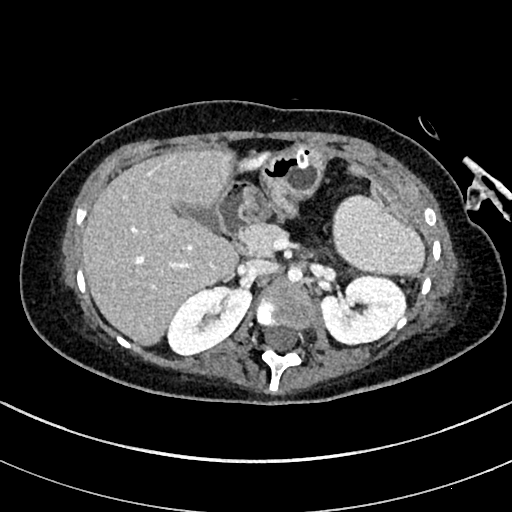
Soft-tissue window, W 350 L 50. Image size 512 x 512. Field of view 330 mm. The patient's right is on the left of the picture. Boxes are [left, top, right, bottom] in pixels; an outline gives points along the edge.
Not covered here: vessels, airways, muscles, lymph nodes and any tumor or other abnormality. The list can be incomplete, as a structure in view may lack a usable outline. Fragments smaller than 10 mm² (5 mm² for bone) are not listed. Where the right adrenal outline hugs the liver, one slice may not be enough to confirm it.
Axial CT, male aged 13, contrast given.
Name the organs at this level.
Liver, right kidney, gallbladder, duodenum, right adrenal gland, small intestine, pancreas, stomach, spinal canal, left kidney and spleen.
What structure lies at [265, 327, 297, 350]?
Spinal canal.
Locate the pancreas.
At [239, 224, 289, 257]; 4.6 cm².
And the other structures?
- Liver: outline 198,150 223,150 232,154 229,175 211,203 176,199 172,204 173,210 189,222 228,241 237,253 237,264 223,277 186,297 156,342 141,343 113,324 92,295 83,260 88,218 103,190 130,167 152,158; 82.6 cm²
- Right kidney: outline 216,287 249,291 251,301 245,314 233,331 215,345 188,355 177,353 172,349 168,339 168,329 172,319 189,298; 16.2 cm²
- Gallbladder: [175, 201, 221, 230]; 3.5 cm²
- Duodenum: [217, 181, 252, 235]; 5.0 cm²
- Right adrenal gland: [223, 273, 234, 282]
- Small intestine: outline 262,151 269,151 271,154 257,168 243,172 237,170 236,168 240,160; [348, 164, 367, 177]; 2.5 cm²
- Stomach: outline 296,143 311,146 324,160 323,173 316,189 299,201 298,213 289,219 281,219 272,212 262,220 246,217 242,212 245,192 251,188 258,188 263,193 260,185 263,167 271,158; 17.1 cm²
- Left kidney: outline 365,276 378,276 394,283 404,295 405,309 396,323 380,337 371,341 346,344 336,339 328,330 321,303 326,296 333,296 347,317 352,319 356,314 361,314 368,305 351,301 346,295 346,289 352,281; 16.0 cm²
- Spleen: outline 353,196 368,198 387,214 415,231 424,251 422,265 417,272 403,275 374,273 356,267 339,253 334,243 333,219 338,207; 21.7 cm²
- Bones: [77, 209, 85, 223]; [77, 271, 85, 291]; [117, 337, 129, 347]; [258, 302, 273, 324]; outline 267,350 271,350 278,356 282,357 289,353 295,353 300,359 300,362 297,365 289,365 282,371 279,376 277,389 275,390 270,389 270,384 272,380 272,370 270,366 262,358 262,355; [397, 318, 405, 328]; [422, 278, 430, 293]; [425, 208, 435, 225]; [433, 241, 440, 259]; [497, 183, 510, 196]
- Skin surface: outline 205,100 256,102 277,106 284,111 296,107 341,110 373,118 423,146 450,174 463,200 472,179 472,174 460,161 464,155 500,179 511,191 511,204 499,196 511,211 511,223 502,220 502,215 488,199 482,202 478,211 466,212 468,218 479,225 492,241 503,264 508,294 495,329 468,351 423,375 330,401 286,405 199,401 157,395 106,379 55,351 30,324 20,294 22,249 29,224 44,194 83,150 105,134 150,112